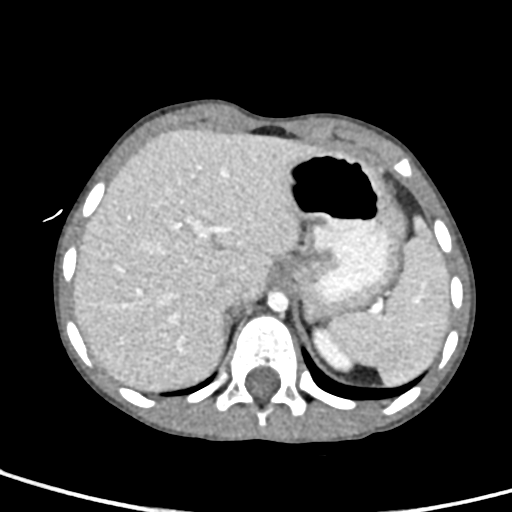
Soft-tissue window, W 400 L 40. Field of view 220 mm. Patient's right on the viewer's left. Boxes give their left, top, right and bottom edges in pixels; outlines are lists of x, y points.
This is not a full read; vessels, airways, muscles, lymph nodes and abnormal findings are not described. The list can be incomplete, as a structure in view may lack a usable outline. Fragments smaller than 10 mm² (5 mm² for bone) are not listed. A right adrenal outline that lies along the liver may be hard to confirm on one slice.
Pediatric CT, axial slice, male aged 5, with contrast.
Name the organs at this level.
Liver, vertebral canal, stomach, left lung, left adrenal, left kidney and spleen.
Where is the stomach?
Outline (317, 152) (340, 152) (371, 166) (391, 191) (406, 224) (391, 284) (368, 304) (322, 319) (308, 310) (294, 279) (295, 269) (308, 255) (311, 226) (298, 214) (286, 187) (291, 165).
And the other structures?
- Liver: outline (180, 130) (274, 137) (310, 144) (319, 149) (295, 159) (285, 172) (284, 188) (297, 213) (299, 233) (295, 246) (270, 264) (261, 293) (253, 299) (238, 301) (238, 286) (230, 281) (221, 282) (212, 291) (220, 313) (223, 340) (215, 368) (191, 385) (149, 391) (118, 380) (91, 353) (76, 320) (75, 278) (86, 226) (116, 176) (150, 140) (160, 134)
- Vertebral canal: left=247, top=367, right=279, bottom=398
- Left lung: outline (304, 351) (307, 353) (314, 364) (326, 376) (340, 384) (360, 388) (377, 389) (391, 389) (406, 385) (409, 385) (409, 387) (396, 395) (374, 399) (352, 399) (335, 395) (324, 390) (316, 383) (306, 364)
- Left adrenal: left=304, top=313, right=313, bottom=323
- Left kidney: outline (315, 328) (322, 328) (332, 336) (343, 353) (350, 361) (352, 365) (351, 369) (344, 372) (339, 371) (332, 367) (319, 354) (312, 338) (312, 333)
- Spleen: outline (415, 214) (422, 217) (445, 262) (448, 322) (439, 349) (429, 364) (415, 377) (397, 385) (387, 385) (374, 366) (353, 361) (329, 327) (339, 316) (373, 314) (384, 308) (403, 270) (404, 247) (414, 235)
- Bone: left=63, top=248, right=76, bottom=280; left=67, top=322, right=91, bottom=365; left=83, top=183, right=104, bottom=216; left=120, top=388, right=154, bottom=407; outline (223, 373) (226, 376) (210, 394) (197, 402) (188, 401) (188, 397) (191, 394) (217, 381); outline (263, 316) (272, 317) (283, 324) (291, 338) (296, 360) (294, 386) (305, 404) (301, 414) (294, 415) (286, 403) (271, 400) (281, 386) (281, 379) (279, 373) (269, 365) (270, 358) (267, 356) (263, 357) (263, 364) (253, 367) (245, 375) (243, 384) (252, 399) (250, 402) (237, 401) (224, 410) (220, 410) (216, 405) (218, 398) (233, 380) (231, 361) (239, 335) (249, 322); left=257, top=409, right=270, bottom=425; outline (305, 371) (308, 372) (312, 381) (321, 390) (333, 396) (349, 400) (354, 403) (354, 406) (349, 409) (336, 408) (302, 389) (300, 387) (300, 380) (301, 375); left=384, top=387, right=420, bottom=414; left=394, top=159, right=410, bottom=175; left=434, top=220, right=451, bottom=251; left=439, top=331, right=457, bottom=367; left=451, top=277, right=462, bottom=308
- Body surface (skin): outline (201, 99) (222, 100) (268, 116) (332, 113) (362, 120) (401, 142) (433, 181) (459, 229) (470, 259) (475, 284) (475, 314) (467, 348) (454, 374) (442, 391) (407, 421) (363, 438) (331, 443) (210, 441) (181, 437) (148, 426) (108, 402) (86, 382) (72, 363) (58, 330) (53, 295) (54, 257) (64, 221) (96, 167) (126, 130) (160, 108)